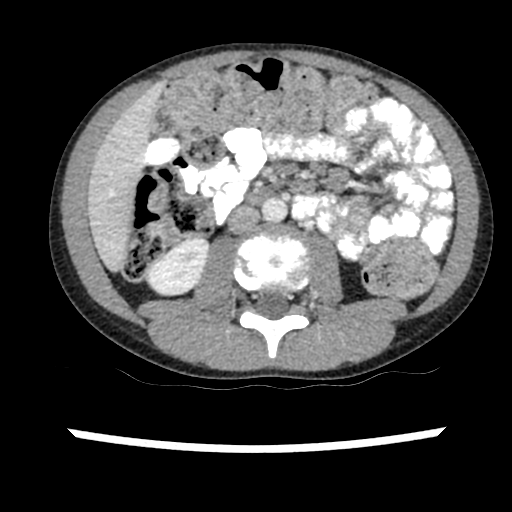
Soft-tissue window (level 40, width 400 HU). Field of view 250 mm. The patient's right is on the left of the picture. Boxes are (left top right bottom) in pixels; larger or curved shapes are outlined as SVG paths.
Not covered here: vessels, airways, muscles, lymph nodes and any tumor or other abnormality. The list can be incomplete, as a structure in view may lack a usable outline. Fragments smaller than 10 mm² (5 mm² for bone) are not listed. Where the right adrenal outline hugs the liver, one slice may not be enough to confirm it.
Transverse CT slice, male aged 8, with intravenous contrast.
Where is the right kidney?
Outline M193 238H204L208 243L207 257L197 282L186 292L178 295H161L155 292L146 281L148 271L177 244Z.
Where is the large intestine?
Outline M163 163H169L178 170L186 194L201 195L210 200L214 213L213 232L208 237H184L156 260L141 280L132 283L121 271L130 248L138 177L144 165Z; outline M258 56H273L303 64L329 77L346 73L365 78L378 85L379 97L367 104L348 107L341 134L325 130L302 133L283 128L229 127L221 136L225 147L234 154L235 163H230V156L226 155L207 169H200L185 158L178 136L149 138L169 80L197 72L222 71L235 62Z; outline M393 237H412L421 240L435 260L437 278L434 286L427 293L413 299L399 301L380 297L364 288L359 267L364 248L369 244L380 245Z.
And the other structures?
- Liver: outline M163 79L166 82L151 119L135 181L127 254L122 265L112 271L100 256L90 231L87 198L92 166L104 138L116 121L143 93Z
- Small intestine: outline M383 96L398 99L426 124L448 162L454 186V219L447 248L440 257H436L421 238L391 235L380 243H367L361 249L359 259L349 262L312 218L292 219L290 205L297 194L317 190L372 197L386 194L388 190L382 183L390 168L381 163L358 174L346 167L323 162L270 160L261 168L242 202L219 226L211 198L188 192L182 173L175 165L169 161L142 163L149 142L174 137L179 140L181 156L197 170H209L226 157L234 166L237 163L236 153L225 144L223 137L227 130L253 128L263 132L284 130L301 135L325 132L341 136L346 130L348 109L374 104Z
- Bones: outline M261 235L273 241H276L279 237L283 241L287 237L290 240L300 242L305 249V253L299 256L302 263L299 267L287 272L286 278L294 286H297L300 281L306 278L307 282L303 286L300 288L293 287L279 281L276 283H263L260 287L249 290L237 281L234 270L238 265V260L241 270L247 276H252L246 264L248 261L238 253L239 248L245 241Z; outline M246 311L260 315L269 320H278L284 316L293 314L302 315L307 319L308 323L303 328H294L287 331L278 341L275 356L270 357L268 355L267 342L264 335L255 328H246L240 323V318L242 314Z
- Skin surface: outline M229 43L308 44L363 58L426 91L450 114L469 140L483 170L491 202L493 234L487 268L475 295L461 314L439 334L407 355L373 371L345 379H199L162 368L119 346L91 325L64 291L50 252L49 216L56 171L75 129L102 96L140 70L183 52Z